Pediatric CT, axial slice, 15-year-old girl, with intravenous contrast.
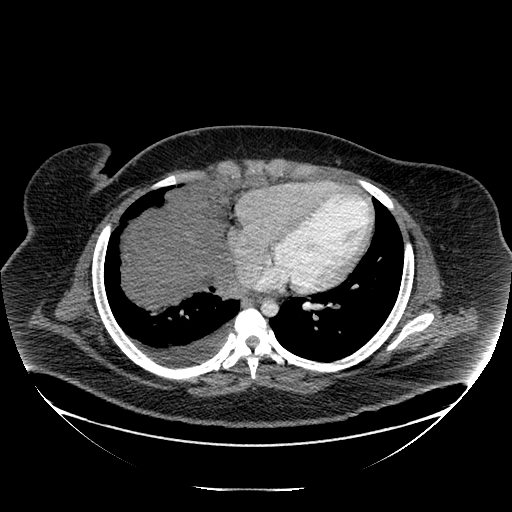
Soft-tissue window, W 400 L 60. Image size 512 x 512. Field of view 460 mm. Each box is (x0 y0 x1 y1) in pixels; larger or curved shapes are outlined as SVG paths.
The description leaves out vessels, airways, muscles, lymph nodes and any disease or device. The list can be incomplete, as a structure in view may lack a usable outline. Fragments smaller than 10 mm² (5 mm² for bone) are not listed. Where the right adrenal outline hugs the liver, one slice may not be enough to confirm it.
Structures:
[{"structure": "right breast", "location": ["outline M83 142L108 145L110 152L99 172L119 186V195L111 208L79 237L62 247H44L32 238L25 224V187L46 159Z"], "area": "58.7 cm²"},
{"structure": "right lung", "location": ["outline M161 188L164 189L162 203L151 205L128 219L120 232L117 249L123 294L151 316L179 308L178 315L187 320L189 315L180 306L195 294H211L223 302L235 300L239 303L237 313L209 333L187 343L167 342L163 347L144 343L121 327L111 309L105 287V260L109 240L121 225V217L139 198Z"], "area": "45.9 cm²"},
{"structure": "heart", "location": ["outline M316 179L350 185L369 197L373 206V227L366 249L345 276L328 289L298 295H263L245 291L237 280L228 240L229 218L236 201L245 192L259 186Z"], "area": "114.2 cm²"},
{"structure": "spinal canal", "location": ["(245 335 260 347)"]},
{"structure": "left lung", "location": ["outline M375 200L391 214L402 239V273L392 308L375 333L343 357L320 361L289 351L277 339L271 319L285 302L293 298L302 300L298 302L300 307L315 322L320 319L319 312L341 308L337 301L321 303L313 299L350 281L349 276L369 250L375 234Z with a hole M355 282L360 287L357 290H350L349 287Z with a hole M315 325L320 328L317 332L313 327Z"], "area": "71.7 cm²"},
{"structure": "left breast", "location": ["outline M384 164L447 167L479 182L495 205L502 235L510 249L511 266L507 282L493 291H479L457 283L442 266L411 210L388 188L359 169Z"], "area": "81.2 cm²"},
{"structure": "bones", "location": ["outline M107 226L110 229L102 276L111 314L138 350L159 366L172 370L199 366L216 355L229 334H238L235 321L241 312L249 308L261 315L266 323V332L271 330L276 340L290 353L320 364L343 360L363 347L391 314L401 290L408 244L414 257L412 286L404 311L387 338L367 357L347 367L319 371L290 363L284 357L278 362L263 353L257 355L255 348L260 340L252 335L245 343L251 352L247 356L258 359L255 377L251 375L248 357L241 356L227 368L221 362L217 369L196 376L170 378L133 361L113 339L100 316L94 295L92 263L98 238Z", "(156 176 175 186)", "outline M360 181L367 182L383 192L390 199L393 206L390 208L385 205L370 193L362 185Z", "outline M425 313L432 314L433 319L431 323L422 330L410 333L400 341L394 348L388 349V347L398 337L403 328L409 322Z"]},
{"structure": "skin surface", "location": ["outline M241 124L324 132L391 158L455 168L486 188L498 209L503 236L511 247L510 293L492 355L468 388L437 389L392 407L343 421L295 427L229 429L140 415L59 379L33 373L26 367L2 297L0 268L25 236L24 187L34 170L61 150L83 141H102L113 150L108 155L106 169L114 172L145 148L174 134L196 128Z", "outline M441 408H445L446 410L444 414L438 419L430 421L429 417L435 411Z"]}]